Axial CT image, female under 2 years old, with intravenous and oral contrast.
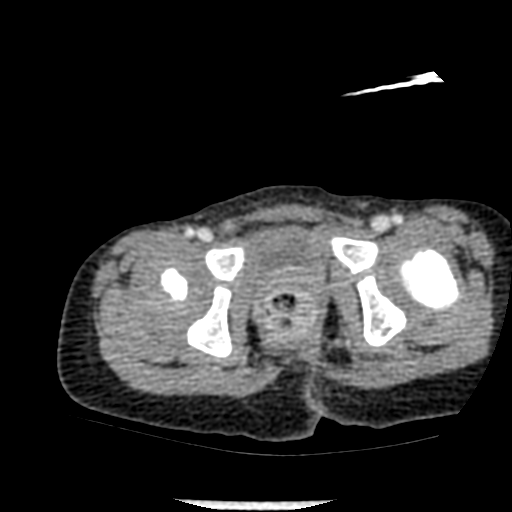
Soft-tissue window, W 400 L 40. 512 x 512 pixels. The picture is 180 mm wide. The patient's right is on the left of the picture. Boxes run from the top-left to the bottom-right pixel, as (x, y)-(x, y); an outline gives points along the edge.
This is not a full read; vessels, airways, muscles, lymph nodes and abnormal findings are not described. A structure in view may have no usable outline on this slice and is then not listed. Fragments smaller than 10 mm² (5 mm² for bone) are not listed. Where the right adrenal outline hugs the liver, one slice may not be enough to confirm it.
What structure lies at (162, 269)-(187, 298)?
Right femoral head.
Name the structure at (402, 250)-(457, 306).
Left femoral head.
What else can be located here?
Urinary bladder: (256, 232)-(320, 279)
Rectum: (260, 288)-(306, 330)
Other bones: outline (218, 286) (221, 286) (230, 292) (229, 303) (226, 310) (226, 323) (231, 351) (224, 357) (218, 357) (194, 347) (188, 342) (187, 336) (189, 328) (196, 321) (204, 317) (212, 306) (214, 290); (205, 247)-(243, 280); (332, 237)-(378, 273); outline (370, 275) (373, 276) (378, 291) (402, 311) (406, 319) (405, 325) (397, 333) (385, 343) (378, 346) (371, 345) (364, 337) (364, 315) (357, 286) (361, 280)
Skin surface: outline (276, 185) (305, 185) (340, 193) (396, 198) (463, 199) (483, 204) (510, 219) (511, 271) (507, 300) (510, 308) (486, 364) (464, 401) (451, 412) (430, 419) (389, 427) (332, 424) (296, 440) (265, 442) (143, 425) (98, 413) (73, 399) (58, 372) (57, 340) (66, 296) (85, 260) (107, 240) (134, 226) (180, 216) (245, 192)